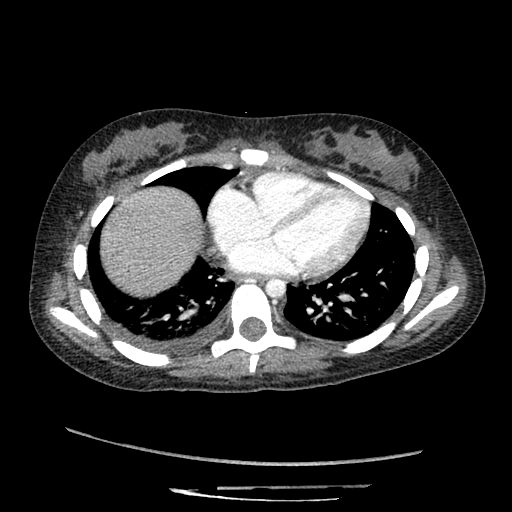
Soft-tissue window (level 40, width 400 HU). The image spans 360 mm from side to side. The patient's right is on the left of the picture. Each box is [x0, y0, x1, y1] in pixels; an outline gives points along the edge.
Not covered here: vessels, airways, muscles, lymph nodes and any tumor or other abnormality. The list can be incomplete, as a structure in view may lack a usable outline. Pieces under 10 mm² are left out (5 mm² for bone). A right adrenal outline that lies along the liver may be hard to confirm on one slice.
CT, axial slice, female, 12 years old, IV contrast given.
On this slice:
- Right breast: outline 161,108 233,116 243,122 243,128 237,139 227,145 117,178 105,188 78,223 64,223 57,219 49,206 50,194 76,149 114,120; area 49.7 cm²
- Right lung: outline 96,230 99,232 98,253 103,272 124,294 140,300 152,298 175,286 196,260 201,258 211,267 222,271 219,281 233,284 228,300 215,317 204,325 193,324 192,319 198,306 192,301 178,308 177,324 172,333 164,337 131,330 109,316 92,285 88,270 88,246; outline 197,166 213,166 225,170 234,170 236,172 233,177 215,191 205,210 202,210 196,200 186,191 172,185 159,184 156,182 159,178 176,170; area 37.5 cm²
- Liver: outline 150,186 175,188 194,199 201,214 202,240 191,265 176,282 155,296 142,298 126,293 107,275 101,260 100,240 111,211 133,192; area 44.1 cm²
- Heart: outline 250,168 292,171 341,184 367,202 367,231 358,248 341,267 313,283 250,271 231,272 226,268 210,233 209,206 214,195 234,175; area 71.9 cm²
- Vertebral canal: outline 251,317 258,318 261,320 266,328 265,332 259,338 254,340 244,337 239,332 241,324 247,318
- Esophagus: [245, 274, 256, 282]
- Left breast: outline 298,114 357,115 399,130 415,141 438,168 449,191 447,199 437,207 426,208 385,187 298,159 280,144 276,136 278,121; area 46.0 cm²
- Left lung: outline 373,204 392,211 413,244 414,269 402,300 373,330 352,339 320,337 298,329 284,315 288,287 317,284 343,267 366,237 with a hole 341,293 347,293 351,298 344,302 338,297 with a hole 315,298 326,304 328,310 324,312; area 46.4 cm²
- Bone: outline 53,308 62,308 71,312 85,326 95,332 96,335 88,335 76,327 64,323 51,312; outline 79,245 85,248 86,254 86,266 84,272 79,278 73,269 73,254 76,247; outline 81,290 87,290 93,296 99,308 100,318 97,323 88,315 82,303 80,296; outline 109,196 113,198 111,206 98,223 94,226 92,225 91,217 93,213 96,208; outline 115,341 125,342 138,349 150,353 161,354 166,358 167,362 159,366 140,364 130,359 119,351 113,343; outline 180,160 183,160 185,162 184,166 169,171 147,183 142,183 143,180 151,173; outline 243,286 255,288 262,293 270,307 272,330 279,336 291,338 295,345 292,348 274,345 258,352 255,351 253,354 257,355 258,360 253,371 249,369 251,352 240,348 233,348 215,357 212,351 214,343 228,340 233,335 234,328 231,317 232,299 235,292 with a hole 246,315 254,315 266,325 266,333 258,342 252,343 248,341 237,331 238,325; outline 243,150 259,150 266,152 267,159 261,165 247,163 241,157; outline 329,172 343,176 361,186 367,190 372,195 373,198 368,199 362,197 344,184 330,177 328,174; outline 388,325 393,326 392,330 384,339 373,347 362,352 350,353 345,351 351,343 371,334 383,326; outline 398,208 404,210 411,218 415,228 412,234 406,230 397,216 396,209; outline 417,280 420,283 419,292 413,304 407,309 405,305 406,296 412,284; outline 454,289 454,295 449,301 444,304 437,305 411,327 407,326 437,297 448,290 451,291; outline 423,246 425,246 428,251 428,264 423,275 421,275 416,267 415,255 418,249
- Body surface (skin): outline 158,108 186,108 250,117 320,112 352,114 387,124 409,137 430,157 445,178 479,254 485,293 481,309 471,326 452,345 421,361 341,383 289,391 134,391 106,385 64,363 38,335 28,304 34,244 44,206 60,171 86,139 114,120